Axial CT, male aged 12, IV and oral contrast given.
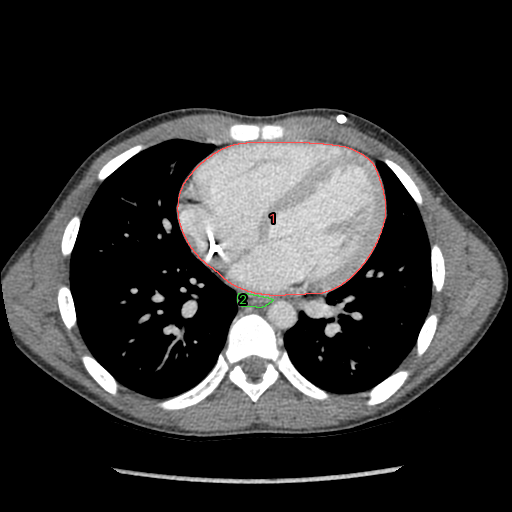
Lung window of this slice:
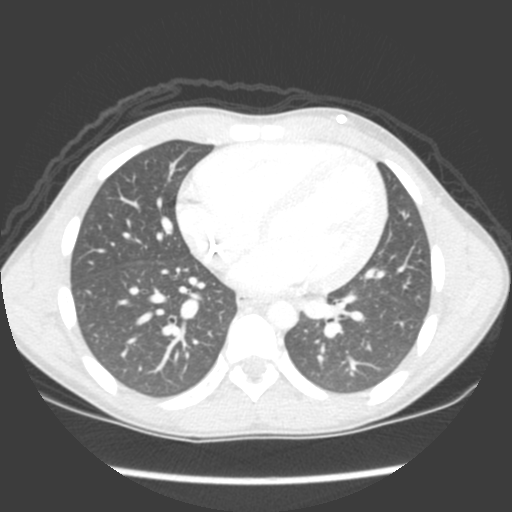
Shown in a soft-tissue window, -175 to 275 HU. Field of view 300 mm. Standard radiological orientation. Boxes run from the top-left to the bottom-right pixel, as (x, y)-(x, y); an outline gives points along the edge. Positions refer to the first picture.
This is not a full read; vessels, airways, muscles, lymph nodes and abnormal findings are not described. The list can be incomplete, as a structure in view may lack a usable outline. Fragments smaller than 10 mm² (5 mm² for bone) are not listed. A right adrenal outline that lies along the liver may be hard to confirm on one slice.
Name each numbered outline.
1: heart
2: esophagus
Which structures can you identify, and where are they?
Vertebral canal: outline (249, 357) (259, 357) (265, 361) (265, 371) (261, 376) (253, 377) (247, 375) (244, 372) (242, 364) (244, 360)
Right lung: outline (169, 140) (212, 146) (181, 181) (175, 199) (175, 220) (193, 257) (234, 292) (236, 310) (227, 327) (223, 345) (209, 370) (187, 389) (155, 397) (118, 380) (90, 350) (78, 324) (70, 264) (82, 220) (102, 184) (137, 154) with a hole (176, 159) (176, 169) (170, 176) (169, 164) with a hole (121, 196) (136, 201) (138, 207) (122, 201) with a hole (164, 216) (173, 224) (170, 234) (166, 234) (161, 226) with a hole (191, 276) (205, 286) (201, 289) (192, 286) (187, 280) with a hole (181, 285) (200, 295) (198, 311) (188, 320) (179, 315) (179, 308) (188, 297) (178, 290) with a hole (154, 288) (166, 296) (164, 302) (154, 304) (149, 300) with a hole (147, 311) (152, 313) (151, 318) (137, 324) (138, 317) with a hole (168, 322) (186, 325) (184, 337) (187, 346) (183, 348) (178, 343) (164, 367) (153, 372) (171, 339) (161, 333) (161, 328)
Left lung: outline (378, 163) (383, 163) (395, 175) (419, 212) (429, 244) (429, 306) (413, 345) (387, 376) (359, 391) (331, 391) (299, 371) (288, 353) (284, 336) (298, 322) (301, 314) (312, 320) (322, 320) (325, 324) (323, 334) (328, 338) (342, 333) (342, 316) (357, 322) (364, 319) (360, 311) (346, 308) (356, 299) (353, 293) (331, 303) (328, 295) (364, 267) (384, 230) (388, 199) with a hole (371, 267) (382, 269) (384, 275) (377, 279) (365, 278) (365, 272) with a hole (322, 345) (325, 350) (320, 363) (317, 356) with a hole (349, 357) (359, 362) (352, 375) (348, 369)
Heart: outline (246, 142) (309, 142) (345, 146) (363, 154) (375, 166) (385, 199) (383, 226) (365, 262) (341, 285) (322, 293) (254, 293) (228, 282) (201, 260) (188, 244) (177, 211) (183, 183) (213, 153)
Esophagus: outline (238, 293) (248, 293) (268, 297) (273, 300) (262, 307) (241, 306) (237, 302)
Bone: outline (63, 288) (69, 291) (73, 301) (73, 307) (75, 312) (75, 319) (69, 326) (66, 325) (64, 322) (58, 305) (58, 295); outline (75, 218) (79, 222) (77, 234) (72, 248) (69, 252) (65, 253) (62, 250) (62, 238) (66, 227); outline (86, 358) (91, 358) (94, 360) (112, 377) (115, 383) (115, 390) (113, 392) (107, 391) (90, 374) (84, 364) (84, 360); outline (136, 146) (139, 147) (139, 150) (119, 165) (112, 172) (105, 177) (101, 177) (99, 175) (101, 169) (109, 161); outline (220, 357) (223, 357) (225, 360) (227, 364) (227, 369) (217, 385) (205, 397) (196, 403) (185, 407) (170, 408) (166, 406) (166, 403) (170, 400) (190, 391) (201, 383) (212, 372); outline (251, 314) (259, 316) (273, 331) (278, 356) (281, 357) (285, 354) (295, 370) (319, 389) (324, 394) (323, 397) (312, 397) (297, 388) (279, 369) (274, 359) (249, 355) (237, 361) (230, 361) (226, 357) (233, 325) (239, 319); outline (235, 125) (256, 126) (260, 129) (265, 126) (277, 126) (280, 128) (281, 133) (278, 136) (266, 138) (260, 132) (254, 139) (242, 141) (235, 139) (231, 135) (231, 128); outline (269, 365) (273, 366) (277, 371) (277, 376) (275, 380) (255, 400) (253, 400) (230, 378) (231, 371) (237, 366) (243, 372) (247, 382) (250, 384) (257, 384) (263, 379) (264, 373); outline (399, 372) (404, 372) (406, 375) (401, 385) (383, 401) (372, 404) (370, 400) (374, 388) (389, 377); outline (389, 161) (400, 167) (412, 180) (419, 191) (421, 197) (419, 201) (417, 201) (408, 191) (388, 164); outline (432, 316) (436, 319) (435, 330) (428, 346) (421, 353) (418, 350) (418, 337) (422, 327) (426, 321); outline (434, 248) (437, 248) (441, 253) (445, 271) (443, 284) (440, 288) (436, 287) (432, 277) (432, 251)
Body surface (skin): outline (184, 108) (211, 108) (256, 116) (329, 108) (360, 116) (391, 134) (485, 231) (510, 271) (510, 290) (477, 344) (446, 375) (400, 410) (357, 427) (329, 433) (223, 437) (161, 433) (106, 413) (43, 371) (24, 354) (14, 338) (1, 299) (1, 267) (43, 217) (79, 166) (96, 149) (141, 120)